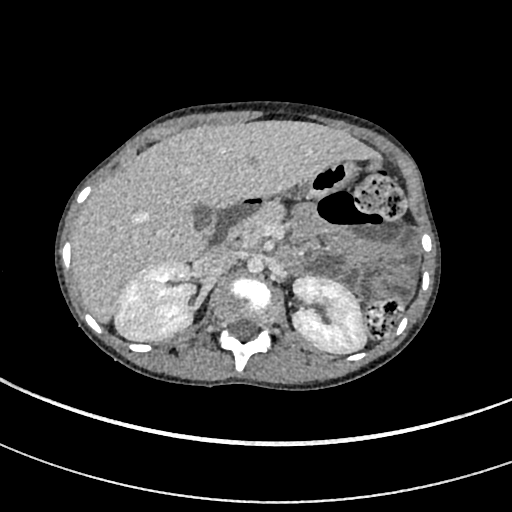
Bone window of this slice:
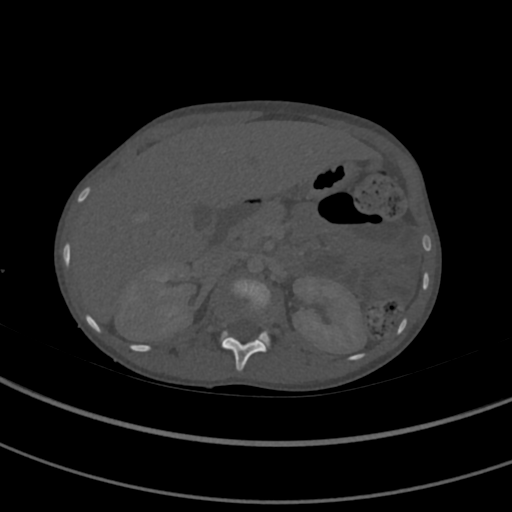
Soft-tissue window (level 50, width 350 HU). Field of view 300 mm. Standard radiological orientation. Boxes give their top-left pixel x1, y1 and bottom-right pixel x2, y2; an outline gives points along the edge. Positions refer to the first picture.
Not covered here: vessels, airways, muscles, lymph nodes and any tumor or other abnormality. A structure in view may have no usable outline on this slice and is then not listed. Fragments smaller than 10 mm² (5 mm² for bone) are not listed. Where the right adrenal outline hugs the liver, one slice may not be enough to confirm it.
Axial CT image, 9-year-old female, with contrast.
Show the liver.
Outline [264, 120, 304, 121, 338, 128, 355, 136, 379, 155, 334, 159, 284, 189, 239, 198, 231, 203, 195, 200, 190, 209, 189, 226, 193, 233, 207, 237, 203, 250, 188, 261, 163, 259, 138, 267, 123, 280, 110, 318, 106, 322, 96, 320, 81, 303, 71, 250, 76, 217, 93, 189, 136, 154, 176, 133, 202, 126].
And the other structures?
- Right kidney: outline [163, 262, 182, 264, 190, 271, 192, 290, 189, 303, 192, 321, 184, 329, 160, 340, 130, 340, 118, 332, 114, 323, 119, 296, 134, 273]
- Gallbladder: x1=192 y1=203 x2=214 y2=231
- Duodenum: outline [257, 197, 265, 197, 265, 201, 257, 213, 242, 223, 232, 226, 229, 230, 227, 238, 222, 244, 207, 249, 210, 242, 210, 237, 207, 231, 216, 219, 218, 207, 227, 207, 241, 200]
- Pancreas: outline [270, 200, 279, 202, 284, 208, 286, 214, 283, 219, 278, 223, 270, 225, 266, 228, 258, 247, 236, 248, 230, 246, 227, 242, 232, 230, 237, 226, 251, 221, 260, 213, 266, 203]
- Vertebral canal: x1=230 y1=318 x2=259 y2=339
- Small bowel: outline [347, 189, 351, 191, 353, 206, 360, 213, 376, 214, 393, 223, 406, 222, 419, 229, 419, 271, 415, 293, 409, 303, 394, 295, 362, 302, 337, 279, 317, 274, 293, 274, 277, 260, 276, 251, 290, 236, 289, 215, 293, 205, 314, 202]
- Stomach: outline [343, 160, 354, 161, 358, 167, 357, 174, 345, 185, 318, 197, 307, 200, 286, 199, 278, 196, 278, 194, 283, 193, 304, 181, 323, 166, 332, 162]
- Left kidney: outline [301, 276, 329, 279, 350, 291, 359, 305, 363, 319, 366, 343, 361, 349, 352, 353, 329, 352, 317, 347, 298, 330, 292, 321, 292, 314, 305, 304, 295, 294, 292, 284]
- Large bowel: x1=354 y1=159 x2=407 y2=220; x1=364 y1=298 x2=404 y2=341
- Bone: x1=62 y1=244 x2=70 y2=266; x1=78 y1=187 x2=90 y2=202; x1=86 y1=315 x2=100 y2=332; x1=130 y1=344 x2=149 y2=351; outline [224, 331, 235, 338, 241, 344, 253, 341, 262, 332, 266, 331, 269, 338, 269, 345, 265, 351, 253, 353, 248, 358, 243, 368, 241, 370, 238, 370, 236, 368, 234, 353, 230, 349, 224, 348, 221, 344, 221, 336]; x1=233 y1=279 x2=269 y2=309; x1=349 y1=354 x2=364 y2=360; x1=397 y1=319 x2=406 y2=333; x1=422 y1=235 x2=431 y2=251; x1=422 y1=272 x2=429 y2=289
- Body surface (skin): outline [255, 100, 321, 106, 363, 118, 387, 131, 416, 163, 435, 223, 441, 269, 435, 300, 424, 323, 390, 360, 357, 379, 333, 387, 309, 391, 277, 391, 250, 385, 198, 387, 147, 377, 113, 359, 88, 337, 72, 315, 58, 283, 54, 249, 60, 218, 73, 191, 91, 170, 137, 131, 164, 114, 201, 104]